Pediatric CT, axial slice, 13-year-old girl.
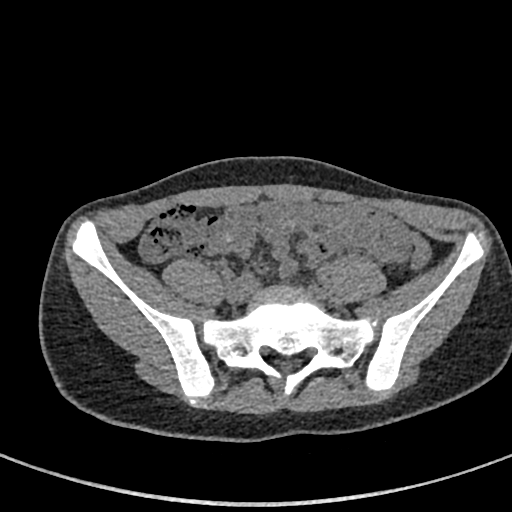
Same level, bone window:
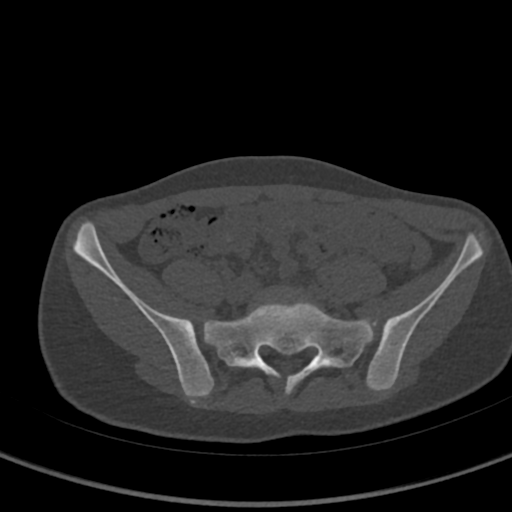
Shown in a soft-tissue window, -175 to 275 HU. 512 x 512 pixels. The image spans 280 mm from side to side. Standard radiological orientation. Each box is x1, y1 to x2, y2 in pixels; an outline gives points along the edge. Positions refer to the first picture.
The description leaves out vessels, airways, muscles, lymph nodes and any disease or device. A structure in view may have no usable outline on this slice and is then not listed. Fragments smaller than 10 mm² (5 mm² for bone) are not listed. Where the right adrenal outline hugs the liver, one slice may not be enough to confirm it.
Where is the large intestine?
Outline [179, 203, 201, 206, 220, 215, 211, 239, 196, 256, 175, 256, 158, 265, 146, 263, 138, 251, 138, 244, 146, 225, 161, 210]; x1=410 y1=232 x2=431 y2=270.
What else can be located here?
Small intestine: outline [255, 200, 357, 203, 379, 209, 409, 226, 409, 256, 403, 265, 387, 267, 366, 253, 354, 250, 312, 264, 300, 252, 302, 246, 298, 243, 294, 254, 300, 268, 289, 277, 278, 275, 279, 264, 270, 246, 260, 236, 256, 238, 248, 260, 232, 254, 207, 256, 225, 210]; outline [214, 260, 228, 262, 231, 265, 233, 271, 238, 276, 244, 270, 250, 270, 257, 278, 259, 284, 253, 291, 248, 294, 244, 295, 238, 293, 233, 290, 223, 280, 220, 273, 213, 264]
Skeleton: outline [86, 221, 93, 224, 107, 260, 132, 292, 151, 308, 170, 316, 188, 319, 192, 323, 197, 345, 213, 379, 213, 385, 207, 395, 185, 394, 174, 359, 157, 328, 117, 284, 73, 250, 76, 234]; outline [297, 302, 312, 304, 328, 316, 342, 321, 366, 319, 373, 332, 372, 339, 363, 346, 351, 365, 319, 367, 301, 379, 288, 394, 285, 392, 287, 377, 311, 361, 318, 352, 315, 347, 308, 346, 288, 354, 269, 345, 261, 345, 258, 353, 279, 374, 277, 377, 257, 367, 228, 365, 218, 356, 217, 347, 204, 340, 204, 323, 208, 320, 230, 322, 244, 318, 261, 305, 292, 305]; outline [470, 233, 478, 240, 483, 250, 482, 255, 453, 279, 417, 323, 405, 346, 398, 374, 392, 385, 380, 390, 370, 388, 366, 383, 368, 368, 378, 348, 387, 319, 417, 305, 445, 279]
Outer skin contour: outline [242, 156, 310, 158, 396, 188, 460, 200, 478, 209, 490, 220, 510, 251, 510, 363, 481, 387, 437, 409, 382, 427, 338, 435, 295, 435, 252, 443, 177, 439, 111, 425, 71, 404, 50, 376, 38, 331, 44, 274, 55, 238, 65, 220, 94, 200, 139, 188, 198, 164]